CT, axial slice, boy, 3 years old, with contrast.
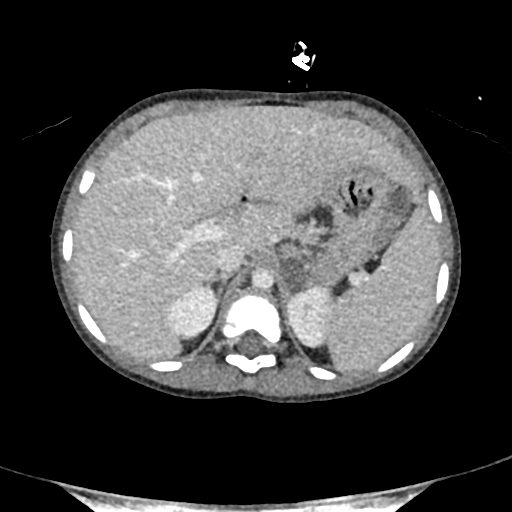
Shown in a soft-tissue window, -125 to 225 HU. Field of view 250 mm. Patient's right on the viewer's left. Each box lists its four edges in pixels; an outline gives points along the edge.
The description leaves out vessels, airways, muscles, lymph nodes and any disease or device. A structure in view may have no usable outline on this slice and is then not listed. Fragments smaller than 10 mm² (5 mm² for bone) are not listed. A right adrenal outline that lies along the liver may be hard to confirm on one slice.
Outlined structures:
| Label | Position |
|---|---|
| Liver | outline (240, 105) (297, 107) (365, 122) (386, 134) (407, 155) (423, 179) (423, 189) (417, 191) (406, 187) (369, 165) (356, 163) (348, 166) (282, 238) (270, 243) (222, 247) (217, 252) (217, 268) (211, 277) (169, 303) (167, 326) (182, 343) (177, 354) (159, 360) (133, 358) (105, 337) (78, 295) (73, 271) (73, 230) (77, 214) (103, 163) (138, 129) (166, 116) |
| Right kidney | left=168, top=287, right=215, bottom=338 |
| Right adrenal gland | outline (221, 272) (228, 274) (230, 277) (221, 292) (220, 301) (218, 305) (217, 293) (221, 281) (218, 280) (210, 285) (206, 285) (215, 275) |
| Spinal canal | left=237, top=331, right=265, bottom=356 |
| Duodenum | left=239, top=194, right=250, bottom=203 |
| Left kidney | left=287, top=285, right=333, bottom=347 |
| Pancreas | left=290, top=223, right=319, bottom=244 |
| Stomach | outline (354, 165) (367, 166) (388, 176) (389, 189) (383, 212) (364, 261) (333, 284) (319, 283) (312, 277) (312, 268) (334, 230) (333, 215) (324, 198) (340, 175) |
| Spleen | outline (419, 209) (432, 216) (442, 243) (434, 300) (427, 322) (377, 366) (359, 373) (341, 373) (335, 368) (326, 343) (334, 302) (340, 295) (372, 277) (388, 247) |
| Large intestine | outline (391, 180) (410, 191) (411, 205) (405, 219) (389, 242) (381, 250) (369, 257) (369, 254) (376, 240) (378, 228) (388, 201) |
| Bones | left=63, top=232, right=71, bottom=258; left=79, top=307, right=103, bottom=339; left=80, top=172, right=93, bottom=191; left=154, top=362, right=179, bottom=371; left=224, top=296, right=279, bottom=341; left=227, top=355, right=274, bottom=371; left=312, top=368, right=332, bottom=379; left=380, top=344, right=411, bottom=370; left=428, top=192, right=441, bottom=220; left=436, top=266, right=447, bottom=299 |
| Skin surface | outline (184, 88) (233, 88) (278, 93) (293, 90) (355, 92) (386, 104) (413, 129) (437, 167) (451, 198) (459, 229) (461, 271) (449, 320) (431, 348) (408, 371) (368, 391) (325, 401) (280, 403) (244, 396) (194, 399) (164, 393) (133, 381) (109, 367) (86, 346) (64, 310) (52, 273) (50, 236) (60, 194) (78, 159) (119, 114) (149, 96) |